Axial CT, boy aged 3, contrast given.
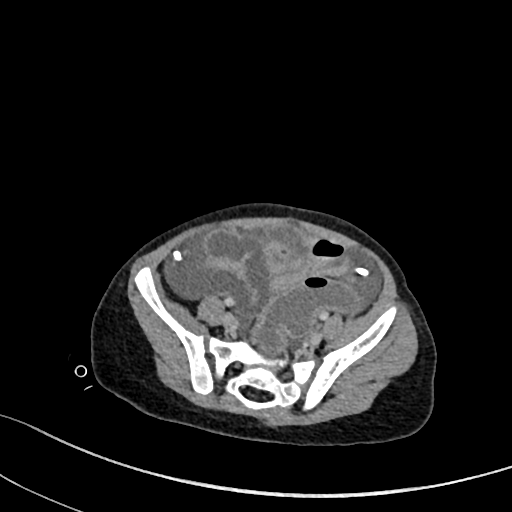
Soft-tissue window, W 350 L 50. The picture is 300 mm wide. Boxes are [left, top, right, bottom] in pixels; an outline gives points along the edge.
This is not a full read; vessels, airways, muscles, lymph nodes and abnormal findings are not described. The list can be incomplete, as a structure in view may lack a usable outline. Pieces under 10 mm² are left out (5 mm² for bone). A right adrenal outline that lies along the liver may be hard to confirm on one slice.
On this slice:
[{"structure": "small intestine", "location": ["outline 281,221 295,222 312,234 363,250 373,260 381,277 381,287 373,301 362,308 361,294 355,286 330,275 310,273 268,298 251,321 247,335 241,338 231,296 211,293 196,300 185,300 171,289 164,278 162,266 167,256 181,261 184,258 177,246 197,232 216,227 259,228"], "area": "43.9 cm²"},
{"structure": "large intestine", "location": ["outline 313,275 333,278 353,287 360,298 358,308 349,313 321,308 313,330 302,338 288,335 287,348 280,356 266,355 255,349 248,337 263,306 290,286"], "area": "16.6 cm²"},
{"structure": "bones", "location": ["outline 144,268 147,268 151,274 155,291 164,309 185,330 202,338 203,355 211,375 211,389 207,393 200,393 194,388 190,363 183,343 177,334 148,303 138,288 136,276", "outline 213,338 222,342 242,342 266,360 278,360 281,367 274,377 281,384 291,384 295,380 295,364 312,362 313,367 307,379 298,385 299,395 293,402 286,405 276,404 269,407 252,408 228,390 229,382 245,371 244,363 237,359 233,360 219,373 216,369 216,356 210,349 210,341 with a hole 244,383 259,389 268,389 276,397 273,401 262,404 249,401 237,389", "outline 391,308 395,310 395,314 379,341 344,369 316,404 307,407 306,397 308,391 325,357 329,353 358,338"]},
{"structure": "skin surface", "location": ["outline 250,202 284,204 341,218 372,237 398,264 423,312 435,345 433,407 426,422 416,432 385,443 335,447 235,439 146,415 111,394 97,381 89,359 92,320 104,292 120,268 143,245 171,227 218,208"]}]